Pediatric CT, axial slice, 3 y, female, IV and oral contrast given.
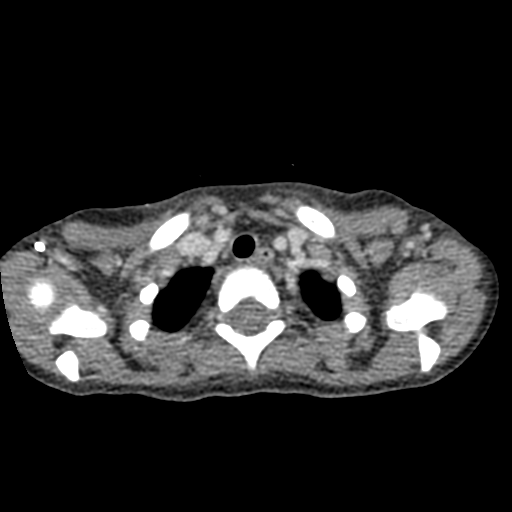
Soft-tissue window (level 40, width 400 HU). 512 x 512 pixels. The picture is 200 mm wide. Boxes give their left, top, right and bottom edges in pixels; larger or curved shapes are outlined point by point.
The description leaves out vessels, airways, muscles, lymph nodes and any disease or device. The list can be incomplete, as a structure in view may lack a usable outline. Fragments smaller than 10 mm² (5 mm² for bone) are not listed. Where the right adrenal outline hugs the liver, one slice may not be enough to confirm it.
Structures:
- Right lung: left=154, top=268, right=211, bottom=331
- Vertebral canal: left=231, top=303, right=265, bottom=331
- Esophagus: left=254, top=246, right=275, bottom=266
- Left lung: left=300, top=272, right=339, bottom=319
- Bone: left=31, top=284, right=51, bottom=305; left=50, top=305, right=106, bottom=337; left=56, top=351, right=78, bottom=380; left=130, top=320, right=148, bottom=340; left=140, top=283, right=158, bottom=304; outline (183, 214) (187, 217) (187, 226) (185, 229) (171, 243) (159, 248) (152, 247) (151, 241) (156, 230) (173, 217); outline (275, 320) (280, 320) (283, 323) (283, 328) (262, 348) (257, 356) (255, 365) (253, 367) (249, 365) (245, 356) (235, 346) (222, 337) (216, 330) (216, 327) (219, 324) (225, 324) (228, 325) (237, 334) (247, 337) (255, 336) (263, 332) (267, 328) (267, 326); left=218, top=268, right=279, bottom=311; left=298, top=207, right=333, bottom=236; left=338, top=275, right=355, bottom=296; left=346, top=311, right=365, bottom=332; left=386, top=292, right=446, bottom=330; left=419, top=335, right=440, bottom=370
- Body surface (skin): outline (256, 182) (305, 182) (337, 190) (379, 190) (398, 196) (452, 226) (489, 259) (497, 278) (493, 318) (473, 352) (458, 367) (432, 383) (359, 397) (261, 393) (168, 401) (138, 395) (78, 395) (55, 389) (30, 372) (1, 311) (5, 305) (0, 274) (2, 251) (39, 228) (82, 210) (152, 202) (200, 186)